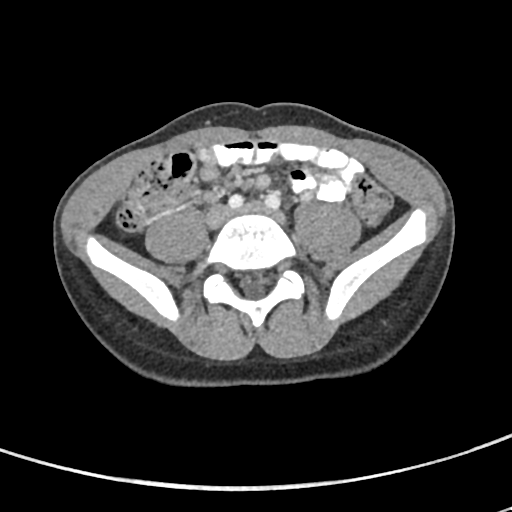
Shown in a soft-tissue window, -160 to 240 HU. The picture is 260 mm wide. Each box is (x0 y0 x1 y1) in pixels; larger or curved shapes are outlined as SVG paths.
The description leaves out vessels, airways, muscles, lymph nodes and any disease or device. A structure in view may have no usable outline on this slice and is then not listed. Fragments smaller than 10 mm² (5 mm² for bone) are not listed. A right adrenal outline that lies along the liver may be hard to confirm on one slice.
Pediatric CT, axial slice, male aged 8, contrast given.
Structures:
The large intestine is at outline M182 150L191 151L197 163L186 200L153 214L137 231L127 232L121 229L116 222V210L134 175L157 158Z; (350 172 394 227). The small intestine is at (190 184 199 193); (190 190 218 205); outline M256 139L329 146L358 160L363 169L351 175L352 190L348 199L343 201H301L287 180L291 164L281 158L239 170L230 186L199 180L197 148L226 141Z; (241 174 270 193). Bones at outline M91 237L111 254L134 267L150 273L161 281L169 291L177 309L178 316L176 319L172 320L162 315L128 283L95 265L87 252V243Z; outline M287 270L295 272L301 278L304 288L302 293L298 298L280 300L266 313L263 321L258 326L253 324L251 317L246 312L225 302H210L203 293L204 282L210 276L219 274L232 292L241 300H261L274 290L278 281Z; outline M244 215H261L272 219L291 242L294 254L261 268L240 269L220 261L209 262L210 252L223 227L230 220Z; outline M417 209L425 214V239L392 258L367 277L346 302L341 313L336 318L330 319L326 313V307L336 278L354 262L386 244L405 225L412 213Z. The skin surface is at outline M219 102H291L318 108L409 147L425 158L442 177L451 195L455 217L447 275L421 327L384 366L358 377L290 385L168 387L148 381L120 363L95 339L75 311L62 285L53 248L54 216L64 192L85 169L108 153L186 112Z.